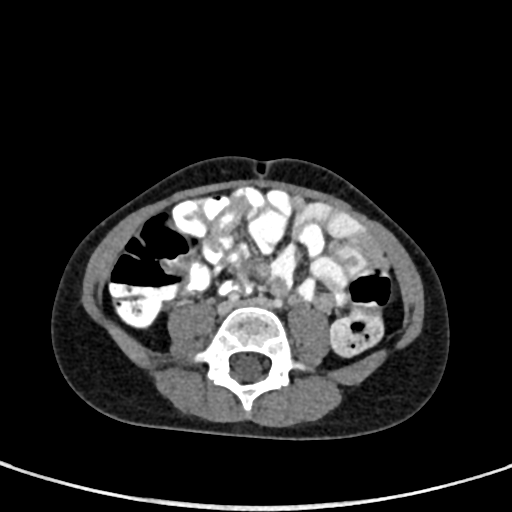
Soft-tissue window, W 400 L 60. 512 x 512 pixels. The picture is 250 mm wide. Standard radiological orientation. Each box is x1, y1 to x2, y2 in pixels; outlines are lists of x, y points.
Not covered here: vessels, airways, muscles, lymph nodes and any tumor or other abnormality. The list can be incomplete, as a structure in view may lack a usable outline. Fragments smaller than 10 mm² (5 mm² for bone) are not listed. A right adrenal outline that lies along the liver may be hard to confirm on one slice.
Pediatric CT, axial slice, 5 y, female, contrast given.
Outlined structures:
| Organ or tissue | Where |
|---|---|
| Small bowel | outline [242, 187, 254, 187, 262, 194, 281, 190, 291, 196, 301, 195, 306, 202, 326, 204, 344, 212, 357, 220, 376, 240, 389, 267, 371, 265, 357, 271, 345, 287, 348, 305, 330, 312, 291, 305, 271, 294, 269, 287, 254, 277, 251, 280, 255, 287, 249, 296, 243, 297, 237, 291, 219, 295, 219, 284, 233, 277, 226, 268, 218, 273, 205, 294, 179, 298, 202, 242, 199, 237, 187, 234, 177, 226, 173, 207, 184, 200, 228, 194]; area 42.8 cm² |
| Large bowel | outline [164, 210, 170, 213, 173, 224, 183, 234, 198, 239, 200, 245, 177, 295, 161, 303, 149, 325, 135, 328, 115, 311, 108, 293, 108, 278, 116, 257, 131, 235, 149, 216]; outline [371, 267, 384, 269, 389, 274, 392, 283, 389, 303, 382, 310, 384, 334, 373, 346, 351, 357, 343, 357, 336, 353, 330, 344, 329, 328, 335, 319, 350, 314, 351, 301, 347, 290, 349, 282, 356, 274]; area 24.9 cm² |
| Bone | outline [244, 308, 264, 310, 277, 318, 284, 331, 293, 364, 287, 373, 286, 384, 262, 392, 247, 409, 234, 392, 209, 377, 209, 364, 198, 358, 209, 347, 226, 318, 233, 311] with a hole [236, 351, 258, 351, 266, 354, 272, 361, 267, 377, 245, 386, 232, 379, 228, 372, 228, 358] |
| Body surface (skin) | outline [223, 156, 262, 161, 298, 159, 322, 166, 366, 195, 426, 255, 444, 294, 449, 347, 439, 383, 428, 400, 410, 417, 383, 431, 342, 439, 286, 440, 212, 435, 118, 421, 93, 408, 69, 385, 54, 354, 51, 322, 60, 279, 77, 246, 101, 221, 157, 182, 196, 162] |